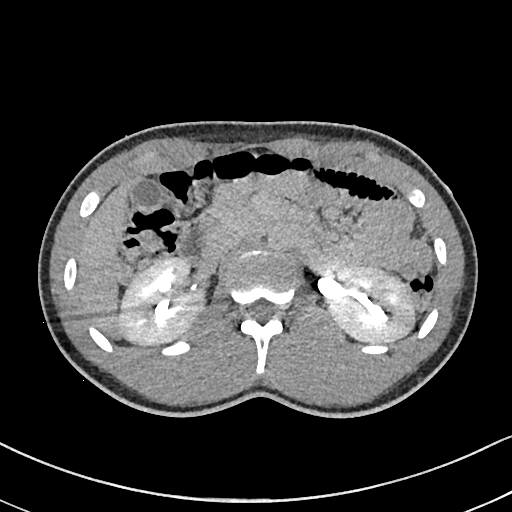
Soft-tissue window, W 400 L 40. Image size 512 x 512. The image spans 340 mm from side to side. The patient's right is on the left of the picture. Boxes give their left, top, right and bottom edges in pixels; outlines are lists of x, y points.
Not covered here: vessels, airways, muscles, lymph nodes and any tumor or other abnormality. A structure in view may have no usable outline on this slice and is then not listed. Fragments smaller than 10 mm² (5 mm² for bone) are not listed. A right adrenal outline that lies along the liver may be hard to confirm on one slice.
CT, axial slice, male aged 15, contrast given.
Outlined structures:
- Spinal canal: left=250, top=300, right=274, bottom=321
- Liver: outline (135, 177) (137, 178) (124, 194) (122, 226) (114, 249) (115, 324) (120, 335) (120, 340) (116, 341) (98, 328) (84, 309) (79, 288) (79, 253) (86, 228) (97, 209) (116, 188)
- Gallbladder: left=132, top=179, right=161, bottom=207
- Pancreas: left=209, top=189, right=257, bottom=231
- Duodenum: left=179, top=219, right=209, bottom=262
- Small intestine: outline (317, 165) (368, 174) (393, 187) (414, 214) (412, 236) (430, 248) (431, 269) (408, 278) (364, 264) (345, 265) (335, 270) (315, 257) (301, 236) (286, 225) (276, 224) (263, 229) (258, 220) (258, 208) (238, 189) (227, 188) (213, 197) (215, 189) (222, 184) (242, 182) (256, 175) (274, 179) (288, 172) (307, 174)
- Large intestine: outline (232, 151) (249, 151) (255, 155) (274, 152) (290, 159) (304, 157) (312, 162) (313, 168) (304, 172) (289, 170) (275, 177) (255, 173) (238, 181) (212, 183) (203, 205) (187, 220) (176, 253) (144, 267) (127, 283) (120, 283) (116, 278) (116, 251) (126, 212) (130, 208) (153, 210) (158, 207) (164, 196) (156, 179) (158, 173) (187, 169) (199, 160); left=408, top=273, right=435, bottom=312
- Right kidney: outline (171, 257) (186, 257) (189, 260) (189, 273) (179, 291) (191, 292) (201, 288) (205, 292) (203, 308) (191, 326) (175, 340) (157, 346) (133, 343) (123, 337) (119, 329) (118, 316) (124, 293) (141, 272)
- Left kidney: outline (347, 267) (383, 270) (401, 282) (411, 296) (415, 311) (413, 328) (406, 335) (389, 342) (365, 343) (347, 334) (337, 324) (328, 308) (328, 302) (338, 298) (354, 299) (377, 320) (387, 315) (385, 308) (367, 292) (353, 290) (342, 284) (338, 275)
- Bones: left=64, top=259, right=76, bottom=289; left=80, top=192, right=99, bottom=216; outline (91, 327) (97, 330) (109, 342) (112, 348) (111, 351) (106, 351) (94, 341) (89, 331); left=162, top=341, right=189, bottom=355; outline (260, 286) (271, 290) (275, 293) (287, 292) (292, 289) (293, 295) (291, 299) (284, 304) (275, 303) (262, 296) (249, 303) (242, 304) (236, 301) (231, 294) (234, 290) (243, 292) (249, 291) (254, 287); outline (247, 319) (253, 320) (261, 326) (264, 326) (271, 320) (277, 319) (282, 325) (282, 330) (278, 334) (274, 334) (268, 341) (264, 370) (261, 373) (258, 373) (256, 371) (258, 356) (255, 340) (250, 334) (246, 334) (241, 330) (242, 322); left=362, top=345, right=387, bottom=354; left=409, top=190, right=424, bottom=207; outline (433, 310) (437, 312) (437, 318) (435, 323) (423, 337) (418, 337) (420, 328); left=434, top=238, right=446, bottom=263
- Skin surface: outline (206, 120) (309, 120) (368, 128) (408, 147) (446, 185) (473, 236) (477, 255) (477, 287) (471, 316) (461, 340) (440, 369) (417, 390) (385, 409) (355, 417) (313, 415) (263, 397) (203, 415) (171, 417) (122, 403) (88, 380) (64, 356) (48, 329) (38, 291) (40, 247) (62, 194) (79, 171) (115, 141) (154, 126)